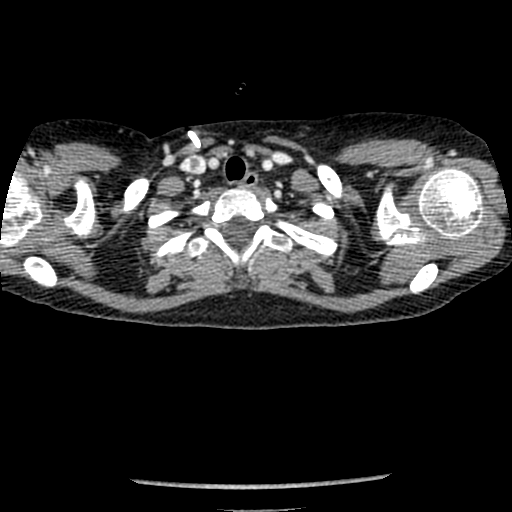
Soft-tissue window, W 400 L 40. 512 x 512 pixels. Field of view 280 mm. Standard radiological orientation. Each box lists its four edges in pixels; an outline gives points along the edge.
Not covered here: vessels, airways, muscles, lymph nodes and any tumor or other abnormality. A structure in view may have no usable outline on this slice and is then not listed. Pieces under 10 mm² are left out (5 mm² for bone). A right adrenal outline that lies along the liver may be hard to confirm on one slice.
Pediatric CT, axial slice, girl aged 9.
Outlined structures:
Spinal canal: outline (238, 217) (246, 219) (251, 224) (252, 234) (247, 241) (235, 243) (227, 237) (225, 230) (226, 224) (231, 219)
Esophagus: left=238, top=172, right=258, bottom=186
Bones: outline (13, 176) (20, 178) (25, 183) (27, 190) (39, 197) (41, 200) (41, 217) (39, 221) (28, 228) (25, 234) (15, 243) (6, 245) (1, 242) (2, 224) (6, 199) (8, 197) (8, 191); outline (30, 257) (40, 258) (48, 263) (56, 277) (55, 283) (53, 285) (46, 285) (40, 283) (26, 271) (24, 263); outline (80, 180) (89, 188) (94, 209) (94, 220) (89, 231) (85, 234) (75, 233) (73, 228) (71, 226) (68, 226) (64, 220) (65, 218) (70, 216) (76, 208) (78, 199) (78, 191) (76, 188) (76, 184); outline (139, 179) (144, 179) (147, 181) (147, 190) (143, 197) (135, 206) (131, 209) (125, 210) (125, 191) (128, 186); left=148, top=210, right=177, bottom=228; outline (183, 233) (190, 233) (185, 241) (186, 244) (196, 238) (203, 238) (209, 242) (209, 245) (205, 248) (205, 251) (199, 255) (191, 255) (185, 245) (180, 251) (176, 251) (173, 253) (168, 252) (161, 256) (157, 254) (158, 250) (166, 242); left=193, top=201, right=209, bottom=215; outline (209, 227) (217, 230) (221, 234) (227, 246) (238, 256) (238, 260) (236, 262) (233, 261) (218, 245) (205, 234) (205, 230); outline (227, 190) (244, 190) (253, 194) (260, 205) (263, 216) (257, 220) (251, 220) (240, 212) (236, 212) (230, 218) (222, 222) (215, 222) (212, 219) (212, 216) (215, 211) (215, 205) (222, 193); outline (279, 222) (285, 222) (310, 233) (329, 238) (336, 244) (335, 249) (330, 254) (326, 255) (297, 242) (288, 235) (287, 237) (291, 241) (291, 246) (289, 249) (287, 248) (285, 250) (281, 250) (264, 245) (264, 240) (262, 239) (250, 255) (243, 260) (242, 256) (252, 244) (253, 237) (261, 226) (266, 225) (277, 233) (285, 235) (287, 234) (278, 225); left=266, top=198, right=276, bottom=211; left=313, top=203, right=333, bottom=219; outline (322, 165) (332, 169) (339, 178) (341, 184) (341, 192) (338, 197) (330, 193) (321, 182) (318, 175) (318, 167); outline (387, 192) (390, 192) (395, 208) (400, 213) (407, 214) (410, 224) (422, 231) (423, 239) (421, 243) (416, 245) (410, 243) (390, 244) (382, 237) (378, 225) (377, 212) (382, 198); outline (428, 264) (434, 264) (436, 266) (437, 273) (435, 278) (427, 287) (415, 292) (412, 291) (410, 289) (411, 282) (417, 273) (425, 265); outline (444, 170) (457, 170) (467, 174) (481, 193) (485, 206) (485, 220) (473, 232) (446, 235) (431, 223) (423, 220) (416, 209) (419, 186)
Skin surface: outline (358, 112) (438, 116) (458, 123) (483, 142) (510, 211) (510, 267) (423, 315) (329, 327) (226, 329) (150, 325) (67, 313) (29, 301) (1, 287) (1, 209) (24, 147) (32, 133) (47, 122) (95, 119) (158, 134) (185, 126) (231, 120) (313, 119)